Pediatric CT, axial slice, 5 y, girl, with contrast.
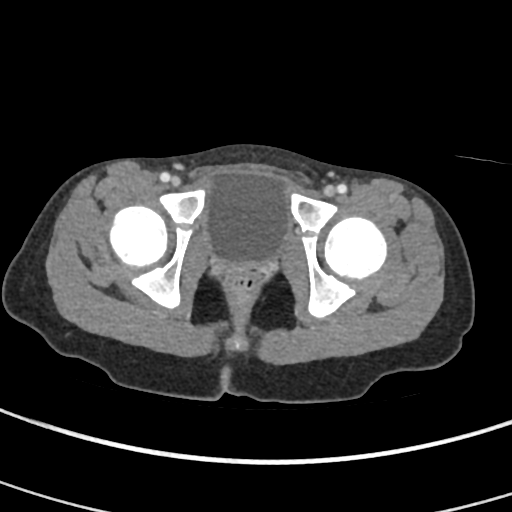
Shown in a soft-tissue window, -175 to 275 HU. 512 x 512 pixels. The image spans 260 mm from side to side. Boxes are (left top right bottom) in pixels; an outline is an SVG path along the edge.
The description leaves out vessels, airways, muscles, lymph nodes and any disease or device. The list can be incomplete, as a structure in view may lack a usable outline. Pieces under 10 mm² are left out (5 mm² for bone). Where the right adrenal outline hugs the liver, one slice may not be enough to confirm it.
On this slice:
Urinary bladder: outline M219 170L260 171L287 180L290 228L273 258L253 264H229L212 254L203 233L206 182L213 172Z
Rectum: outline M233 275H249L255 277L259 281L257 294L249 316L244 325L240 328L235 324L232 318L230 307L226 298V283L228 278Z
Uterus and cervix: (238 265 261 274)
Right femoral head: outline M130 206L149 208L157 213L165 224L167 248L162 257L150 265L132 266L125 263L115 253L110 244L109 232L115 214L119 210Z
Left femoral head: outline M351 217L363 218L375 224L383 234L386 244V257L382 266L373 274L356 280L346 278L336 272L328 264L325 257V244L330 231L341 220Z
Other bones: outline M177 228L186 231L191 230V233L183 255L179 274V303L176 306L169 308L153 300L146 293L136 287L132 283V280L157 267L162 268L172 259L176 250Z; outline M196 190H203L204 192V203L201 211L191 223L175 222L161 203L160 198L166 194L182 193Z; outline M295 193L331 204L337 208L332 216L320 228L317 233L308 229L302 231L300 224L294 217L291 211V196Z; outline M315 235L317 237L315 257L320 269L325 274L331 275L338 281L346 284L355 292L334 311L323 317H317L311 314L308 309L310 277L306 251L302 238Z
Outer skin contour: outline M231 144L273 146L331 164L382 172L407 180L431 194L446 209L461 234L474 281L473 321L454 356L432 369L389 375L362 395L345 401L280 404L241 397L199 401L119 385L88 363L59 353L1 307V274L45 203L73 174L86 166L113 158L175 156Z